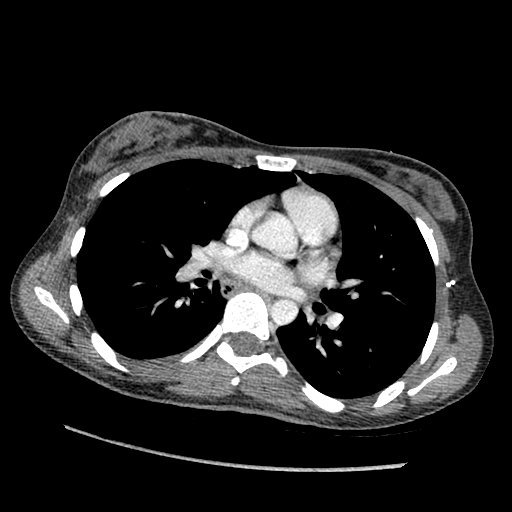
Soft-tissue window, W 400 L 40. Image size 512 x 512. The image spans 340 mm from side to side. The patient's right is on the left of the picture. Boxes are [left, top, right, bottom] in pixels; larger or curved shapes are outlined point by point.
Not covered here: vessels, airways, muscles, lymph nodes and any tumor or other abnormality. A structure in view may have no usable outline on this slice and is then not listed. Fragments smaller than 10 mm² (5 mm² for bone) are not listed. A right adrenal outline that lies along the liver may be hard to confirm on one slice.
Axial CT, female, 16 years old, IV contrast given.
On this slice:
[{"structure": "right breast", "location": ["outline 148,111 202,118 236,132 246,140 238,146 167,147 118,163 89,185 79,185 69,179 76,159 94,138 122,118"]},
{"structure": "right lung", "location": ["outline 186,159 217,162 234,168 255,166 271,172 290,172 295,181 281,191 244,204 219,238 205,245 193,244 189,258 175,273 177,282 186,283 191,288 196,286 197,278 205,276 204,273 209,275 209,286 217,282 225,304 214,327 183,351 161,357 129,357 107,343 86,311 78,287 77,257 86,228 109,193 138,172 with a hole 182,296 185,300 177,307 175,302"]},
{"structure": "heart", "location": ["outline 295,187 312,188 332,202 342,242 341,255 327,283 302,303 267,293 240,280 227,270 220,251 227,227 244,206"]},
{"structure": "esophagus", "location": ["outline 227,279 237,281 243,285 241,290 229,297 224,296 221,292 221,285 223,281"]},
{"structure": "spinal canal", "location": ["outline 239,331 247,331 253,334 257,339 258,346 253,354 245,355 237,353 233,350 231,340 234,334"]},
{"structure": "left lung", "location": ["outline 301,173 354,178 384,194 413,221 433,265 433,316 419,354 396,379 366,395 337,397 317,389 286,354 278,337 280,328 287,328 302,316 315,333 308,339 315,342 313,346 326,360 328,353 322,341 328,331 336,332 342,327 344,315 324,302 322,293 333,291 338,296 357,300 360,297 357,288 366,281 362,277 338,277 338,265 344,254 344,234 338,208 327,193 305,181 with a hole 381,289 388,289 407,305 391,296 382,296 378,293 with a hole 333,337 339,338 345,348 336,346 331,341 with a hole 368,345 373,350 370,369 367,367"]},
{"structure": "left breast", "location": ["outline 360,148 407,156 441,173 458,192 467,208 471,226 470,247 460,250 449,247 434,218 413,195 370,171 340,159 343,150"]},
{"structure": "bones", "location": ["outline 36,287 39,287 49,292 56,304 67,317 67,322 65,322 50,307 40,301 35,291", "outline 72,285 77,287 81,297 82,303 79,314 77,314 74,311 69,295 70,287", "outline 80,228 84,229 81,245 77,252 74,255 72,255 70,252 71,243 76,232", "outline 94,333 97,334 112,350 115,355 116,361 121,366 124,367 126,371 113,366 98,353 91,341 92,334", "outline 123,173 128,174 125,179 106,194 100,194 101,189 106,183", "outline 246,292 257,294 265,304 269,332 267,339 261,340 255,334 246,330 223,332 200,356 187,362 182,361 185,356 201,345 218,325 223,323 228,302 238,294", "outline 222,342 228,344 236,356 249,357 252,355 258,356 263,353 268,353 274,360 276,358 281,358 285,363 287,371 283,375 271,364 260,363 253,365 242,372 239,372 218,354 217,348", "[231, 377, 239, 385]", "outline 257,156 291,158 295,161 295,163 289,170 264,169 258,165", "outline 306,384 308,384 318,392 339,401 343,405 343,407 335,412 323,409 314,403 305,394 303,388 306,386", "outline 399,381 403,382 404,386 402,390 387,403 382,406 376,407 374,404 377,401 379,395 385,389", "outline 450,357 455,358 456,365 449,373 440,375 430,380 413,395 410,395 408,393 409,390 418,386 426,378 434,373", "outline 416,218 419,218 432,230 431,233 436,243 438,252 437,263 435,263 432,258 426,241 420,231", "outline 434,323 436,323 438,326 438,334 431,353 427,359 423,363 421,363 420,361 422,352 430,330"]},
{"structure": "skin surface", "location": ["outline 145,111 190,114 254,140 278,146 337,146 394,152 419,160 440,172 457,189 469,212 471,267 493,329 491,354 473,388 442,410 405,425 371,431 341,431 292,425 249,413 191,409 133,399 89,381 40,350 21,330 12,312 10,290 16,270 52,220 72,166 83,149 118,120"]}]